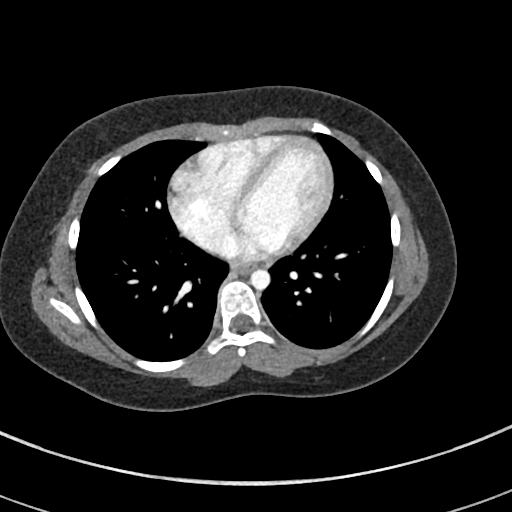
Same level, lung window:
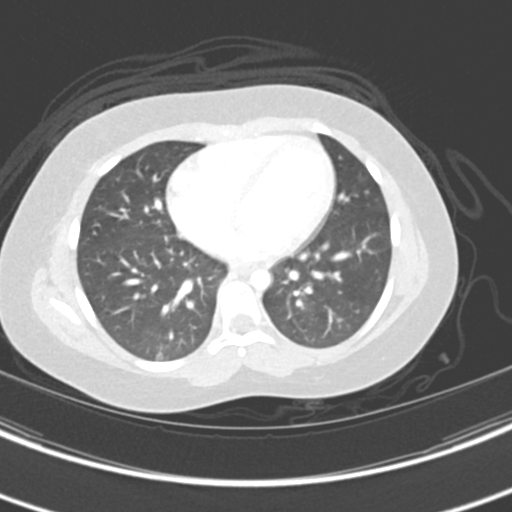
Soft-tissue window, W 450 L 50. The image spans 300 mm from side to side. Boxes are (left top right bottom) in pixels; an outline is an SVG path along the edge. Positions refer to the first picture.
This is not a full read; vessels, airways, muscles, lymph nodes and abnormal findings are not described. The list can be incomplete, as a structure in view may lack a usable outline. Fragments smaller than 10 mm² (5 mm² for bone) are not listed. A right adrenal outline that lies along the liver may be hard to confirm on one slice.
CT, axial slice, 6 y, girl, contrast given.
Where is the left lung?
Outline M321 134L341 143L363 163L379 185L389 214L391 261L385 286L365 322L335 345L307 347L292 341L277 329L262 304V295L272 283L271 268L299 250L320 226L332 204L336 185L334 168L318 138Z with a hole M340 251H347L349 255L342 260H334Z with a hole M292 269L299 274L297 280H290L287 276Z with a hole M312 271H320L324 276L319 280L311 274Z.
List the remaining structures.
Spinal canal: (230 314 252 333)
Right lung: outline M165 140L202 144L169 176L165 187V206L177 236L226 264L227 272L217 287L211 326L201 344L182 357L153 361L126 350L102 326L82 288L76 267V250L82 213L96 183L123 158L149 144Z with a hole M157 197L162 202L160 210L153 207Z with a hole M132 277L140 282L129 286L125 281Z with a hole M185 279L194 282L192 290L173 310L163 315L162 306L171 301Z with a hole M186 299L194 303L193 308L185 306Z
Heart: outline M266 134L307 136L321 146L332 172V191L327 208L305 238L280 257L266 261H239L214 255L177 228L167 204L170 179L186 160L204 148L226 140Z
Esophagus: (231 263 258 276)
Bones: outline M52 298L60 302H63L70 307L77 316L79 322H73L58 310L50 302Z; (68 220 79 247); outline M76 288L80 290L87 300L93 312L95 325H93L84 315L76 297Z; (98 156 119 174); (137 360 182 372); outline M231 282L243 283L251 290L255 298L260 318L256 323L251 316L239 311L230 319L228 330L231 333L242 336L248 332L260 331L269 336L273 341L270 343L255 341L246 345L227 344L222 346L215 353H211L208 350L211 341L223 332L222 309L219 302L221 291Z; (238 348 245 355); (312 123 330 133); outline M390 280L392 281V289L385 307L375 322L365 332L362 333L372 317Z; (366 161 381 182); (391 215 400 245)
Skin surface: outline M271 85L312 88L368 108L403 138L431 178L449 219L457 268L447 307L417 352L384 378L345 393L321 397L247 395L177 411H144L108 403L57 378L27 358L1 329V241L30 186L57 146L87 120L128 102L172 94Z